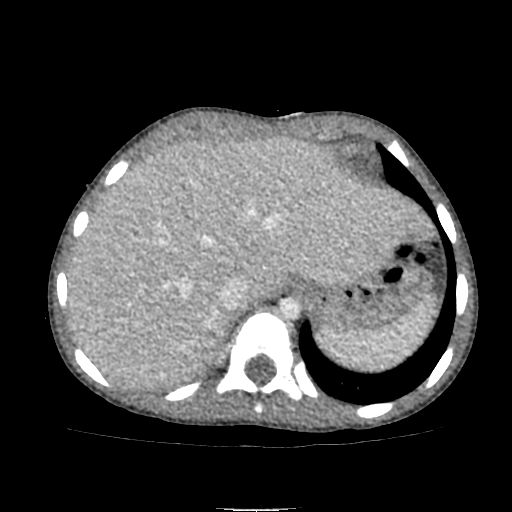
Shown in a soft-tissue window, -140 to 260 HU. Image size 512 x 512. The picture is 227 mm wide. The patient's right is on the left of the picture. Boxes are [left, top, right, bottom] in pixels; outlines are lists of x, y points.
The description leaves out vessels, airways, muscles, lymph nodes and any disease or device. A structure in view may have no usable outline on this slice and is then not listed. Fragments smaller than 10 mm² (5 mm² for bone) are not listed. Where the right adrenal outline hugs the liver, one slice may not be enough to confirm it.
Axial CT image, 4 y, boy, contrast-enhanced.
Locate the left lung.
Outline 379,145 417,181 435,209 438,224 453,252 455,316 445,350 431,372 416,387 390,401 352,403 329,395 310,374 298,344 303,324 308,322 316,348 336,366 358,374 381,374 403,364 424,344 438,321 448,285 448,265 441,233 415,199 386,180.
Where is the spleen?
Outline 430,292 436,296 436,307 426,335 412,352 390,367 378,371 361,371 346,367 330,357 318,339 317,331 323,324 341,330 377,328 388,324 402,316.
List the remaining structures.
Liver: outline 274,137 319,146 355,179 402,194 427,217 436,234 398,239 384,262 347,283 329,285 291,274 277,291 247,298 228,315 219,347 209,363 177,383 135,385 114,377 92,362 77,343 70,327 67,282 78,243 107,194 133,167 167,146
Spinal canal: [245, 355, 275, 383]
Esophagus: [293, 281, 317, 297]
Stomach: outline 395,263 419,268 433,278 431,288 403,313 389,321 364,326 335,324 320,314 318,302 324,292 341,288 383,265
Heart: [328, 137, 382, 180]
Large intestine: [393, 239, 440, 268]
Skeleton: [59, 273, 67, 305]; [73, 211, 88, 236]; outline 77,349 81,350 97,368 102,377 107,382 107,385 104,385 98,381 83,368 75,356 75,351; [105, 162, 127, 184]; [166, 383, 198, 400]; outline 262,312 276,316 286,325 289,348 293,357 290,374 297,385 294,368 302,362 305,373 317,393 315,397 302,392 298,399 294,399 282,389 264,392 261,388 271,381 277,369 274,361 263,352 250,357 243,368 245,375 257,388 254,392 231,389 220,393 217,390 228,372 232,346 239,331 250,317; [357, 403, 391, 417]; [388, 142, 408, 165]; [426, 348, 452, 387]; [437, 206, 455, 242]; [456, 274, 465, 313]
Outer skin contour: outline 195,107 228,108 266,116 319,111 360,114 388,127 418,157 455,214 471,262 477,297 475,330 467,355 452,380 429,403 391,423 332,433 301,433 249,425 187,425 119,407 88,388 69,369 54,340 48,312 50,268 63,228 87,186 126,142 164,116